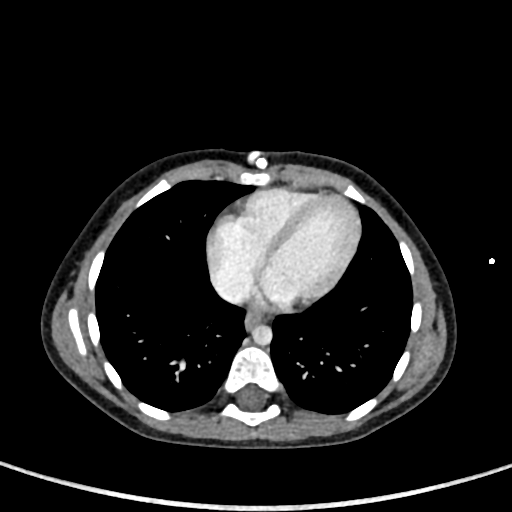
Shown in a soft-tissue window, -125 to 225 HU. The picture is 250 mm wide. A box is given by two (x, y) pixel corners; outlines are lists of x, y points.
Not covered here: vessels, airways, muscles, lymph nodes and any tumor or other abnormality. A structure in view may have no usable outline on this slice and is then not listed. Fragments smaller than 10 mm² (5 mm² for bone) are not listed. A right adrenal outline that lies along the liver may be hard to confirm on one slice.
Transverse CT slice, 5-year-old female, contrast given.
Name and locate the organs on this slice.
The right lung is at outline (182, 182) (225, 182) (250, 189) (217, 212) (203, 242) (209, 283) (220, 299) (243, 311) (245, 333) (215, 392) (198, 405) (171, 411) (133, 393) (108, 358) (96, 313) (96, 284) (106, 253) (125, 222) (141, 206) with a hole (182, 355) (188, 362) (186, 371) (180, 375) (178, 384) (174, 382) (168, 388) (176, 367) (167, 363); 55.8 cm². Heart: outline (272, 188) (336, 192) (352, 204) (359, 218) (359, 239) (344, 270) (326, 293) (299, 311) (270, 312) (231, 303) (218, 294) (210, 278) (207, 237) (220, 213) (249, 194); 36.7 cm². Spinal canal: outline (249, 383) (257, 384) (267, 394) (267, 399) (264, 405) (257, 411) (247, 411) (241, 408) (237, 402) (237, 393). Esophagus: (246, 312)-(261, 327). Left lung: outline (362, 207) (373, 211) (387, 227) (409, 274) (409, 332) (391, 376) (380, 390) (352, 409) (326, 413) (300, 405) (288, 393) (272, 360) (273, 325) (279, 316) (303, 314) (339, 284) (362, 239); 39.5 cm². Bones: (69, 310)-(85, 352); (88, 254)-(103, 285); (88, 315)-(99, 342); (105, 364)-(119, 386); (140, 181)-(168, 203); (140, 404)-(167, 419); outline (229, 405) (235, 406) (242, 412) (264, 412) (271, 406) (276, 406) (278, 408) (278, 413) (273, 417) (254, 425) (250, 425) (239, 419) (226, 415) (224, 413) (224, 410); outline (249, 348) (257, 348) (268, 357) (277, 382) (277, 385) (274, 389) (266, 389) (252, 381) (244, 384) (234, 391) (227, 389) (226, 383) (236, 356) (240, 352) (246, 351); (242, 174)-(268, 184); (346, 187)-(361, 200); (349, 400)-(374, 419); (394, 354)-(408, 378); (401, 244)-(413, 270); (412, 305)-(421, 329). Skin surface at outline (200, 149) (282, 150) (329, 156) (366, 172) (391, 194) (437, 258) (449, 285) (455, 312) (456, 337) (451, 364) (438, 386) (422, 402) (372, 433) (339, 447) (288, 452) (209, 451) (162, 445) (138, 435) (96, 407) (58, 372) (43, 344) (41, 314) (52, 279) (72, 243) (100, 204) (132, 174) (160, 158).